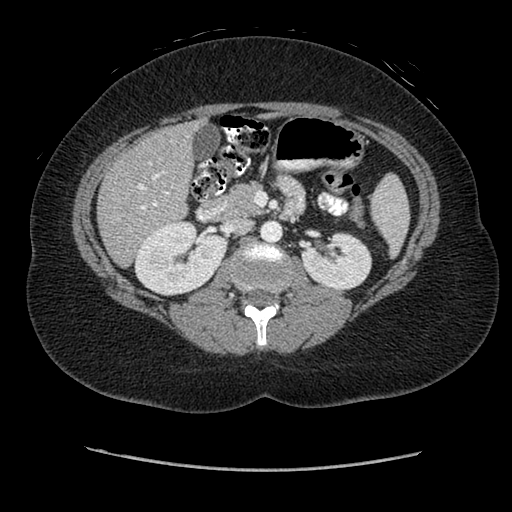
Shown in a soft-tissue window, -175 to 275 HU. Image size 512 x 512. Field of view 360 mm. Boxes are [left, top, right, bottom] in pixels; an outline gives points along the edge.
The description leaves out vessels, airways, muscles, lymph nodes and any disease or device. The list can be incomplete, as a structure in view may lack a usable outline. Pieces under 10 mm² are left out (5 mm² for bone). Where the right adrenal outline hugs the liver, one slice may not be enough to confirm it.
Pediatric CT, axial slice, boy aged 13, IV and oral contrast given.
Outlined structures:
| Organ or tissue | Where |
|---|---|
| Vertebral canal | [249, 289, 271, 304] |
| Liver | outline 201,118 207,120 195,126 189,137 193,164 186,200 187,213 150,232 139,243 129,266 120,266 109,255 98,227 97,198 104,176 123,153 151,134; [256, 112, 283, 118] |
| Gallbladder | [191, 124, 219, 159] |
| Spleen | [371, 173, 409, 258] |
| Stomach | outline 299,116 324,118 357,133 364,148 357,164 352,168 321,165 303,172 275,169 272,157 276,134 284,122 |
| Pancreas | [226, 181, 263, 216] |
| Duodenum | [195, 195, 233, 222] |
| Small bowel | [275, 173, 306, 220]; [317, 191, 347, 216] |
| Large bowel | outline 224,113 242,113 263,123 269,129 270,140 264,150 248,154 249,165 238,177 228,181 220,194 196,201 190,195 190,187 196,176 198,165 216,156 220,148 227,143 225,134 215,121 217,116; outline 325,170 342,170 351,175 361,187 360,196 364,203 364,228 362,229 358,227 349,218 349,208 352,200 350,192 346,191 344,193 337,194 329,190 324,185 320,175 |
| Right kidney | outline 176,222 191,223 196,233 189,248 175,257 175,264 184,264 190,253 207,236 222,237 226,247 221,261 208,280 189,291 170,295 146,287 136,275 135,262 141,244 152,232 |
| Left kidney | outline 337,232 350,234 357,238 365,245 371,257 370,268 365,278 359,284 346,289 335,289 316,281 306,270 301,257 302,251 307,248 316,250 328,259 338,257 340,249 331,240 332,235 |
| Bone | outline 247,305 251,305 260,311 268,306 274,307 277,305 275,314 268,320 266,324 266,342 262,345 260,345 257,342 257,330 253,320 244,312 245,307; [246, 245, 281, 260] |
| Body surface (skin) | outline 234,36 291,36 361,58 390,73 427,105 461,149 475,180 479,215 497,257 499,291 495,315 483,342 461,366 445,377 402,395 335,406 299,407 263,398 225,411 189,413 103,395 65,373 43,348 28,312 26,282 31,255 32,202 48,160 78,119 121,76 179,46 |